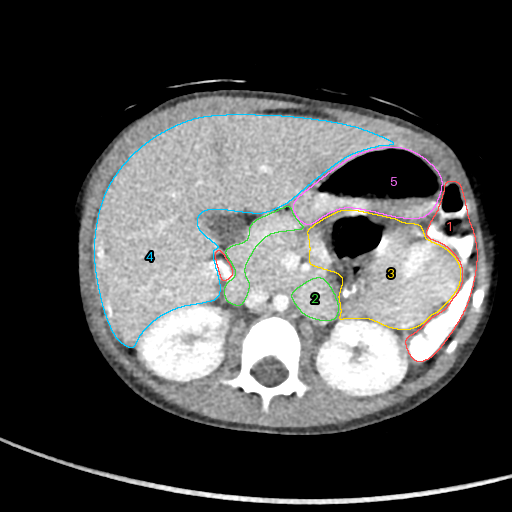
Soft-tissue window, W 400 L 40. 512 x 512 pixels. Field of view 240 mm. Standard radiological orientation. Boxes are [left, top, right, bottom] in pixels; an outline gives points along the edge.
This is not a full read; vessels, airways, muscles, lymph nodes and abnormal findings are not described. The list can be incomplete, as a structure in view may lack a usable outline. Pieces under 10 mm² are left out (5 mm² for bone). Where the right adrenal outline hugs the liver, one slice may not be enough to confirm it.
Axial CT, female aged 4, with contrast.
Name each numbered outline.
1: large intestine
2: duodenum
3: small intestine
4: liver
5: stomach
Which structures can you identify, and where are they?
[{"structure": "spinal canal", "location": ["outline 266,356 277,358 284,365 284,377 282,381 277,384 265,385 261,383 255,376 254,367 256,363"]},
{"structure": "liver", "location": ["outline 226,114 326,120 367,130 393,144 371,147 345,157 287,203 270,211 203,211 197,218 197,225 218,246 213,251 213,259 220,284 219,295 214,300 185,305 161,315 142,332 133,347 128,347 115,337 110,328 95,272 95,229 104,194 128,158 156,135 193,118"]},
{"structure": "gallbladder", "location": ["outline 210,211 228,211 239,215 245,221 247,226 247,233 245,238 241,241 230,244 222,244 212,239 203,231 200,226 201,216"]},
{"structure": "stomach", "location": ["outline 382,147 411,150 438,171 441,191 428,214 419,218 403,218 345,207 311,224 298,219 293,203 299,195 345,160"]},
{"structure": "pancreas", "location": ["outline 297,231 305,233 307,250 300,253 287,249 281,255 282,264 297,276 296,283 289,289 281,291 269,291 252,283 247,275 247,267 261,243 274,234"]},
{"structure": "duodenum", "location": ["outline 285,206 291,208 293,214 303,227 301,229 279,231 266,236 255,247 245,265 244,271 249,282 249,288 244,301 240,305 228,302 224,295 224,287 234,276 235,270 225,253 226,249 246,240 249,234 249,227 256,219", "outline 316,277 323,278 329,284 335,294 338,304 338,312 334,319 319,320 305,315 296,306 291,297 292,292 297,287"]},
{"structure": "small intestine", "location": ["outline 340,210 358,210 420,225 425,237 447,249 459,264 460,281 451,298 423,323 410,329 388,327 368,318 340,319 338,296 342,278 333,271 310,264 307,234 315,223"]},
{"structure": "large intestine", "location": ["[215, 250, 232, 280]", "outline 447,181 458,182 463,192 476,242 475,276 465,310 452,332 431,357 416,361 408,353 406,338 443,310 462,282 462,268 456,256 446,246 426,235"]},
{"structure": "right kidney", "location": ["outline 193,306 214,306 228,314 223,356 219,365 210,373 190,381 173,381 155,375 138,357 137,349 142,336 165,315"]},
{"structure": "left kidney", "location": ["outline 347,320 378,324 401,339 407,364 402,378 391,389 368,396 350,395 331,387 318,372 316,355 320,346 328,340 332,328 338,322"]},
{"structure": "bones", "location": ["outline 272,318 286,320 297,334 300,344 297,378 306,389 300,396 295,391 287,395 272,396 266,410 262,396 258,392 246,392 241,386 234,387 224,381 232,380 239,375 243,341 252,326 with a hole 270,354 275,355 284,363 289,370 289,376 278,386 267,388 249,374 249,369 256,361", "[448, 342, 455, 351]", "[473, 288, 483, 310]"]},
{"structure": "skin surface", "location": ["outline 220,87 288,92 348,102 393,114 431,131 458,150 473,166 485,194 497,241 494,300 483,332 462,367 440,390 417,407 380,423 327,434 285,435 215,427 174,415 139,396 114,373 93,344 76,304 69,257 72,215 82,183 107,145 134,119 176,95"]}]